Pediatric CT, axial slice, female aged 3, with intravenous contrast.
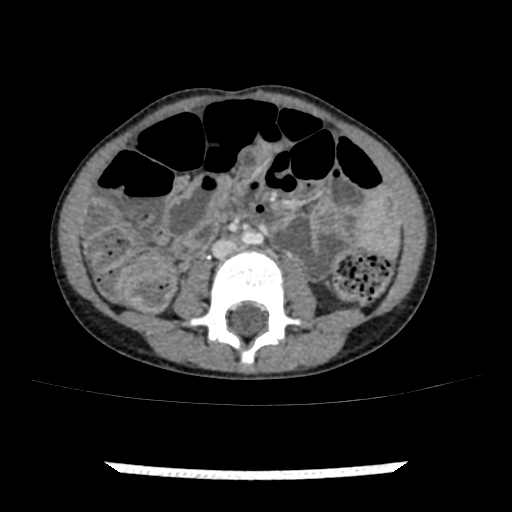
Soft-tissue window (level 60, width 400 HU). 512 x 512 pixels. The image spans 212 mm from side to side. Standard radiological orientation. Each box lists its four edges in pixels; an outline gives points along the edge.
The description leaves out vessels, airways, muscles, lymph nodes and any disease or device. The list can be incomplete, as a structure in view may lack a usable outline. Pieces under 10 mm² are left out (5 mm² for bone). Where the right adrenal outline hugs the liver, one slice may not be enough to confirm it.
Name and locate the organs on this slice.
| Label | Position |
|---|---|
| Small intestine | outline (286, 104) (327, 118) (368, 153) (395, 204) (401, 232) (399, 252) (394, 255) (357, 245) (337, 254) (325, 277) (312, 281) (303, 274) (292, 256) (269, 241) (263, 223) (236, 217) (221, 226) (199, 258) (178, 261) (170, 248) (174, 238) (166, 219) (173, 199) (199, 172) (232, 175) (241, 154) (254, 144) (263, 126) (277, 123) (280, 110) |
| Large intestine | outline (238, 97) (272, 102) (278, 107) (277, 116) (275, 121) (259, 127) (252, 143) (237, 156) (231, 172) (188, 170) (175, 173) (174, 187) (164, 212) (165, 230) (171, 238) (167, 250) (177, 272) (175, 294) (159, 314) (111, 303) (96, 287) (81, 246) (82, 219) (101, 171) (121, 148) (134, 150) (136, 135) (154, 122) (208, 102); outline (357, 248) (366, 248) (390, 256) (396, 262) (395, 271) (388, 286) (378, 299) (369, 306) (338, 297) (332, 288) (331, 273) (335, 260) (340, 255) |
| Bones | outline (244, 252) (263, 254) (276, 265) (281, 276) (283, 312) (286, 317) (299, 322) (287, 323) (283, 328) (283, 337) (275, 344) (259, 347) (250, 363) (242, 360) (243, 352) (249, 350) (256, 339) (269, 330) (269, 312) (263, 304) (254, 300) (242, 300) (226, 310) (226, 329) (238, 339) (238, 347) (216, 338) (210, 339) (206, 324) (191, 323) (193, 319) (202, 318) (209, 312) (212, 289) (219, 269) (227, 260) |
| Skin surface | outline (264, 85) (296, 88) (331, 104) (367, 126) (390, 145) (414, 172) (428, 197) (436, 226) (434, 266) (419, 306) (392, 338) (370, 353) (334, 369) (295, 378) (236, 380) (187, 375) (137, 361) (108, 347) (74, 316) (54, 273) (50, 249) (51, 224) (64, 187) (106, 136) (152, 102) (190, 88) (235, 92) |